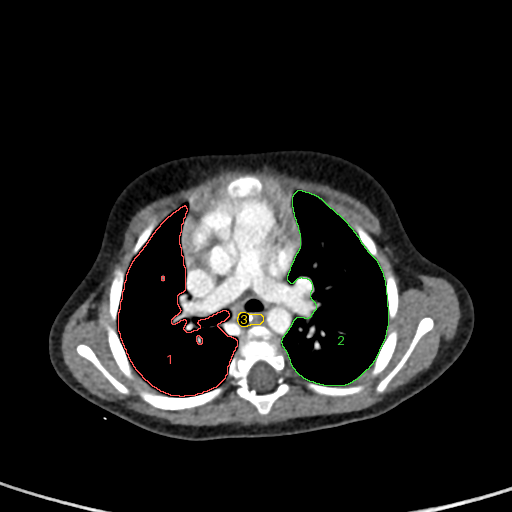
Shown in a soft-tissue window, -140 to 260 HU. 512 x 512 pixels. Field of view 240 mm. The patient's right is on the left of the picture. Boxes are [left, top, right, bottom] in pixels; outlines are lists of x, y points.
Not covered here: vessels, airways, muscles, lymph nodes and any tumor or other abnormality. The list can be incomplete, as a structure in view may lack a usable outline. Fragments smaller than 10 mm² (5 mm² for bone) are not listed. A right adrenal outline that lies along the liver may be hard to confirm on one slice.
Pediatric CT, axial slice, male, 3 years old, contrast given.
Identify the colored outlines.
1: right lung
2: left lung
3: esophagus
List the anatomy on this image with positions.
- Right lung: outline 184,205 187,211 179,243 185,267 185,290 177,296 181,310 171,322 174,324 185,319 183,328 190,332 200,327 198,320 226,310 229,316 217,325 237,340 237,346 225,378 216,387 195,395 179,396 160,391 135,369 120,338 118,312 132,261 160,224
- Thymus: outline 216,191 220,193 221,197 218,201 206,206 193,222 190,231 188,249 185,253 182,242 182,230 190,209 199,201; outline 276,192 283,193 289,200 291,213 299,235 299,245 288,214 272,198 272,196
- Heart: outline 241,198 266,200 284,213 295,239 295,254 275,297 260,297 247,289 226,306 207,307 192,295 187,284 193,230 209,209
- Esophagus: [237, 312, 263, 326]
- Spinal canal: outline 262,361 271,366 276,374 276,382 274,386 267,391 257,390 251,385 249,381 252,368 257,363
- Left lung: outline 297,190 318,196 348,223 377,260 385,279 388,306 385,339 369,368 345,385 323,385 303,378 292,367 281,343 293,320 309,317 316,308 310,297 312,284 308,279 301,277 293,283 287,280 300,247 300,234 292,207 292,196
- Bones: outline 79,345 87,346 93,352 103,368 127,391 121,392 117,389 90,360 80,355 77,351 77,347; outline 109,328 115,333 124,351 130,376 125,374 120,369 113,356 109,344; [110, 273, 122, 318]; outline 150,227 151,229 147,238 137,250 134,250 141,235; outline 215,390 219,390 218,393 208,401 199,405 181,409 163,409 156,407 147,401 143,396 143,394 146,393 154,396 162,396 168,398 190,398 200,396; outline 247,177 254,178 260,183 261,187 258,193 253,196 232,196 228,191 229,185 240,178; outline 255,326 262,326 269,332 269,336 265,341 274,347 276,356 280,355 283,358 283,367 277,370 264,359 256,360 245,375 247,390 249,392 253,390 257,396 265,396 274,393 282,384 285,384 288,388 273,401 266,413 261,413 253,403 238,393 238,389 241,387 238,382 242,378 240,376 236,377 230,373 230,366 233,360 237,362 238,360 243,360 245,358 241,349 248,341 254,340 260,342 265,340 261,335 248,337 250,330; [311, 385, 360, 395]; [358, 230, 375, 254]; [374, 332, 396, 373]; outline 426,317 432,320 432,328 420,337 402,366 390,379 386,386 381,391 379,391 379,384 401,361 412,343 419,323; [387, 277, 398, 316]
- Skin surface: outline 285,149 334,154 368,172 389,196 416,247 462,284 471,300 473,326 455,361 429,385 380,415 327,429 272,437 213,440 167,437 106,411 69,387 52,363 50,332 61,308 90,268 110,211 126,186 152,167 181,157